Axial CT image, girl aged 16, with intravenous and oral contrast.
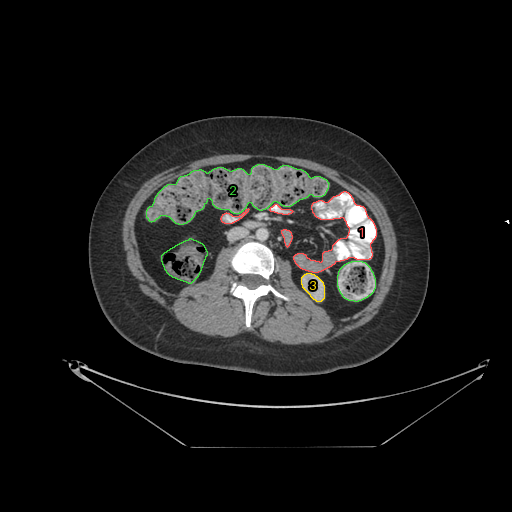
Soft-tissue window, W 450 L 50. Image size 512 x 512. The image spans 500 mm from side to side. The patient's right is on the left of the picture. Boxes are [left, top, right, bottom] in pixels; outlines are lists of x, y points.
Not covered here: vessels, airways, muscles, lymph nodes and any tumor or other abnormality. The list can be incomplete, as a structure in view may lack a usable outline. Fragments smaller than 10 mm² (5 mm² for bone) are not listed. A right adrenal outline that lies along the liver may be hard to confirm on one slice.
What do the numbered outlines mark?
1: small bowel
2: large bowel
3: left kidney
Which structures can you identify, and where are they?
| Organ or tissue | Where |
|---|---|
| Vertebral canal | [243, 273, 262, 288] |
| Duodenum | [242, 220, 266, 229] |
| Small bowel | outline 248,208 248,211 241,218 232,223 224,223 220,219 222,214 226,212 233,216 238,216; outline 274,204 277,204 282,209 290,209 293,211 288,214 270,211 270,207; [281, 229, 292, 247]; outline 343,191 348,192 357,205 365,208 368,217 375,225 376,236 370,244 371,258 356,259 349,257 336,261 318,272 300,268 293,259 295,254 303,253 311,260 320,262 324,251 330,250 338,239 347,236 349,228 342,217 320,219 314,215 311,209 313,202 318,200 327,202 |
| Large bowel | outline 257,164 274,169 282,165 301,169 311,178 320,176 326,179 328,188 322,196 310,194 290,206 274,201 259,210 249,202 239,213 217,208 208,198 203,208 183,224 175,223 165,215 151,222 146,217 146,210 157,193 167,184 175,184 180,176 199,169 207,173 217,167 230,171 241,168 249,174; [161, 238, 207, 283]; [337, 261, 375, 301] |
| Left kidney | [301, 273, 324, 301] |
| Bone | [232, 242, 274, 278]; outline 239,285 254,290 261,285 269,285 287,299 277,296 271,290 269,290 265,295 261,295 258,297 253,303 251,310 251,318 248,327 245,321 246,310 244,301 242,298 237,297 233,294 233,289 235,289 |
| Body surface (skin) | outline 218,116 290,116 332,124 367,141 395,170 425,227 429,275 425,297 415,320 385,352 361,365 328,373 274,377 164,359 135,346 111,325 96,297 88,263 90,223 101,194 115,174 154,139 183,124 |